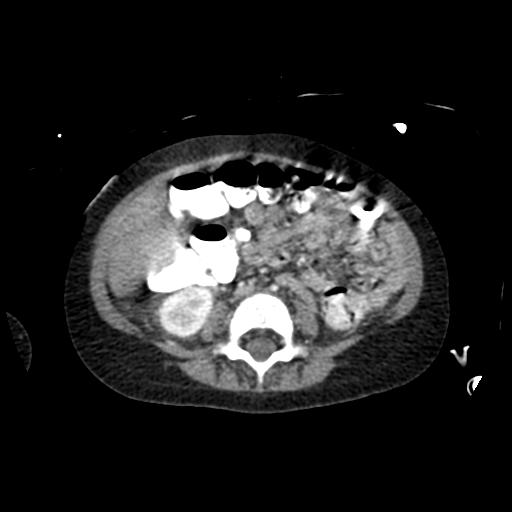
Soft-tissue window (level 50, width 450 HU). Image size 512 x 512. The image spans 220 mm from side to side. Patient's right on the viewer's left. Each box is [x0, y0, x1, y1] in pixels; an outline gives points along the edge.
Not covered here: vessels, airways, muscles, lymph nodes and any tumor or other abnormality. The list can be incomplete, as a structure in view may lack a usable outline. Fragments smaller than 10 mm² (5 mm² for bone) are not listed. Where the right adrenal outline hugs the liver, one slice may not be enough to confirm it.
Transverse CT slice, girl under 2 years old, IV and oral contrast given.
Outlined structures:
- Liver: outline 153,184 160,184 164,189 167,210 174,223 173,234 165,249 145,273 138,290 127,298 118,299 107,282 110,242 116,227 133,202
- Large bowel: outline 236,157 306,166 356,183 360,191 352,199 321,194 301,214 290,211 281,203 263,204 259,201 237,209 231,214 231,219 248,228 252,235 239,245 238,265 232,281 215,286 191,284 165,293 150,291 146,277 176,233 176,222 167,203 166,181 176,174; [318, 282, 369, 331]
- Right kidney: [158, 286, 213, 338]
- Small bowel: outline 363,193 376,198 386,208 401,240 407,266 404,289 382,309 372,312 369,296 364,290 332,280 320,288 315,313 289,287 274,280 276,275 293,270 295,265 292,262 272,268 250,265 242,258 242,245 257,239 252,225 242,215 247,206 256,203 282,205 291,214 300,216 323,195 357,200
- Bone: outline 258,293 267,293 282,301 292,324 291,344 301,350 287,361 278,360 274,362 263,373 260,381 257,371 245,360 240,358 230,359 219,350 221,346 230,341 230,323 238,306 247,297 with a hole 252,327 271,327 284,337 285,347 275,351 263,362 255,361 237,345 239,336
- Body surface (skin): outline 260,133 300,136 343,152 382,174 421,210 439,241 448,273 448,325 439,353 418,376 394,389 342,403 287,412 248,413 166,405 133,399 115,391 98,379 78,355 64,310 66,271 90,204 113,176 163,146 197,136